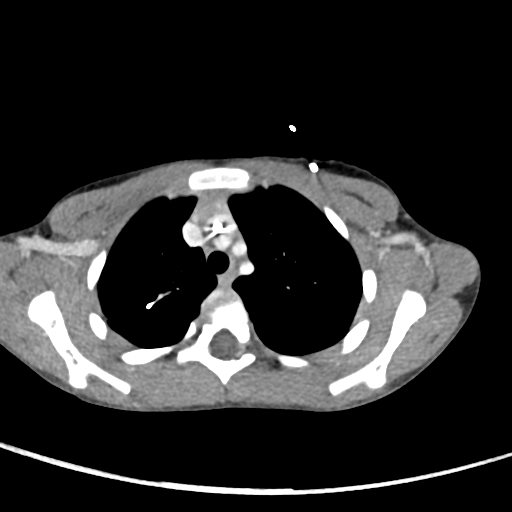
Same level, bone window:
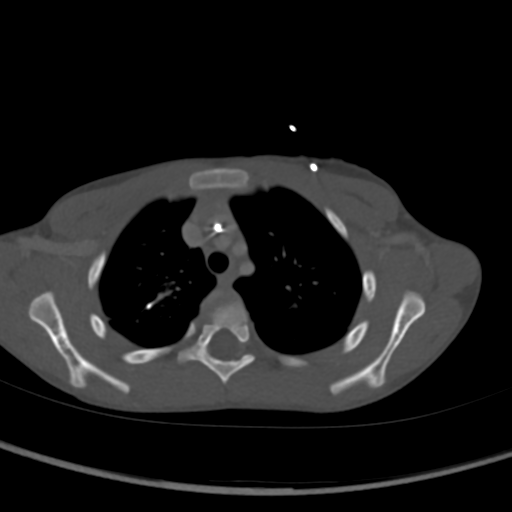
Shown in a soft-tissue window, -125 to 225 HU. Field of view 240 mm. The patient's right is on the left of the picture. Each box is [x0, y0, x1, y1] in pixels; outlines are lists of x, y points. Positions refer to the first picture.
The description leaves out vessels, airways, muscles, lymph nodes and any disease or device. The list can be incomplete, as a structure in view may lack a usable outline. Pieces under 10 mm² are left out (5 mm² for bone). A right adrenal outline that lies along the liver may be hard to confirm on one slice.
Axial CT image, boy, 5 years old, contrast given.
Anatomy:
The spinal canal is at [210, 329, 238, 359]. Right lung: outline 190,198 194,201 179,229 181,239 188,248 201,251 215,284 201,299 197,314 176,341 145,347 110,324 111,318 104,311 100,299 100,279 116,241 144,208 157,200 179,202 with a hole 173,279 181,289 150,310 145,310 143,306 164,289 166,281; 24.5 cm². The left lung is at outline 272,188 285,188 306,200 349,247 361,277 361,292 345,332 332,343 305,353 283,353 266,344 238,291 238,280 256,271 238,223 238,199 259,191 268,192; 33.2 cm². The thymus is at [194, 190, 228, 221]; 1.8 cm². Esophagus: [220, 267, 236, 286]. Bones at outline 47,291 52,292 54,295 55,303 61,313 67,334 75,348 82,356 100,369 127,383 130,387 127,393 92,373 88,373 85,376 86,385 84,387 75,387 69,382 69,371 65,360 54,347 45,330 32,321 28,315 31,301 36,296; [87, 252, 105, 289]; [89, 313, 106, 338]; [122, 348, 170, 364]; outline 237,301 240,302 246,315 249,338 242,343 228,328 222,327 211,337 207,350 212,357 223,361 238,360 244,354 253,355 253,361 233,373 225,383 207,366 197,360 178,361 179,352 191,347 202,333 203,326 212,323 211,315 216,308; [189, 168, 248, 189]; [280, 357, 306, 366]; [325, 208, 348, 237]; outline 406,291 415,292 421,296 425,303 425,312 408,328 402,340 393,351 386,366 384,383 379,387 372,388 364,381 360,381 339,393 333,394 329,388 332,383 360,370 380,354 388,341 396,311; outline 364,320 367,320 368,327 362,340 351,351 343,353 342,351 345,337 353,327; [362, 270, 376, 302]. Skin surface: outline 243,156 323,158 358,166 382,180 425,227 463,246 474,256 480,281 473,307 451,342 417,376 380,399 336,412 219,409 144,413 109,409 82,401 53,386 1,349 1,233 35,222 71,191 108,176 175,160.